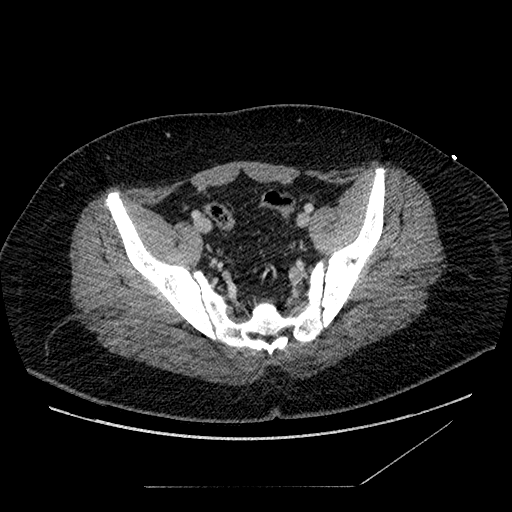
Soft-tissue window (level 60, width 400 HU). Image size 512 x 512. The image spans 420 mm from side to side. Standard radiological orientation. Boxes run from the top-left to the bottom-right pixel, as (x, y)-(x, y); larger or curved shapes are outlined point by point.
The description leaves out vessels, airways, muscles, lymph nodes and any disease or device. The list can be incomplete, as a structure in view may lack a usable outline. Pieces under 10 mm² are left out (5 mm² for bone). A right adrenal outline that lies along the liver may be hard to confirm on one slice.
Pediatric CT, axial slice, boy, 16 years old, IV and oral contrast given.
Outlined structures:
Large bowel: outline (209, 201) (219, 202) (223, 204) (231, 212) (234, 218) (234, 224) (232, 227) (227, 230) (223, 230) (205, 212) (204, 205); outline (270, 189) (286, 193) (293, 198) (293, 206) (288, 213) (287, 218) (282, 212) (268, 209) (261, 204) (261, 194) (264, 191). Bone at outline (378, 169) (383, 171) (381, 234) (349, 295) (331, 321) (308, 341) (297, 339) (292, 325) (275, 331) (249, 331) (246, 334) (251, 340) (268, 344) (279, 338) (287, 340) (282, 348) (270, 352) (263, 348) (230, 345) (194, 327) (133, 266) (107, 205) (108, 196) (116, 193) (145, 249) (161, 262) (181, 266) (192, 275) (201, 273) (222, 300) (225, 314) (234, 323) (249, 321) (255, 308) (261, 304) (271, 305) (283, 318) (295, 318) (310, 303) (310, 279) (316, 265) (321, 263) (325, 269) (331, 256) (352, 243) (360, 233). The body surface (skin) is at outline (270, 104) (330, 106) (380, 118) (452, 156) (496, 192) (509, 215) (511, 272) (509, 295) (493, 346) (437, 379) (374, 405) (330, 417) (276, 420) (256, 425) (197, 425) (135, 415) (94, 403) (33, 375) (16, 344) (2, 295) (0, 248) (49, 172) (84, 144) (138, 120) (170, 114) (229, 112).